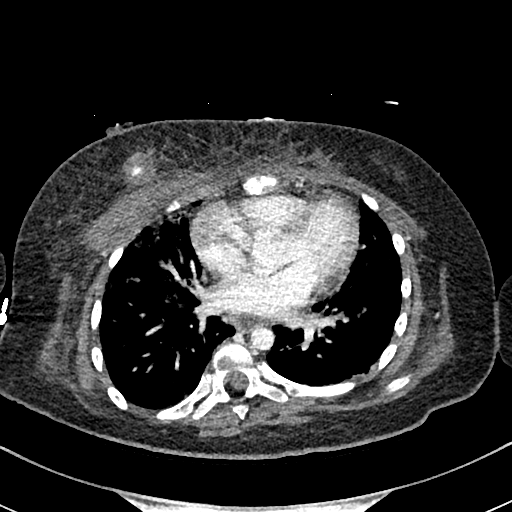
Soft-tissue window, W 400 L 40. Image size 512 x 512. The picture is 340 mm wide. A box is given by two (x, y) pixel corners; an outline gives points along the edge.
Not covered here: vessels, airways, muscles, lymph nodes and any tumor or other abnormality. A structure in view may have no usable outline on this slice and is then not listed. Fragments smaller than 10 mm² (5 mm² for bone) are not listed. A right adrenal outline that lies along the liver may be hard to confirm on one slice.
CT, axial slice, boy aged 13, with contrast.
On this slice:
Vertebral canal: (230, 375)-(245, 388)
Right lung: outline (182, 219) (187, 221) (189, 241) (201, 267) (199, 274) (192, 259) (189, 260) (191, 275) (187, 277) (181, 276) (169, 258) (166, 261) (160, 259) (158, 264) (198, 302) (191, 313) (197, 320) (199, 334) (204, 333) (211, 316) (234, 331) (214, 347) (191, 392) (163, 407) (144, 407) (127, 399) (110, 377) (100, 338) (102, 301) (107, 286) (111, 284) (110, 274) (124, 251) (131, 244) (138, 248) (142, 245) (142, 231) (149, 229) (157, 242) (166, 223) (179, 224) with a hole (159, 323) (163, 324) (160, 329) (145, 335) with a hole (177, 351) (180, 354) (180, 367) (175, 370) (173, 366)
Left lung: outline (362, 204) (385, 224) (401, 269) (401, 303) (389, 342) (367, 370) (341, 381) (323, 385) (293, 381) (275, 371) (266, 358) (274, 344) (273, 327) (301, 329) (303, 339) (299, 345) (306, 350) (315, 334) (319, 336) (324, 328) (333, 327) (338, 320) (344, 323) (349, 320) (342, 311) (325, 315) (316, 311) (314, 306) (340, 289) (363, 247) (359, 240)
Heart: outline (282, 194) (312, 201) (333, 200) (353, 212) (358, 224) (358, 241) (347, 271) (336, 289) (290, 318) (226, 311) (218, 305) (214, 277) (193, 245) (190, 233) (192, 220) (202, 209) (219, 201)
Esophagus: outline (237, 315) (258, 316) (259, 321) (254, 328) (242, 332) (236, 327) (234, 323) (234, 318)
Bone: (91, 300)-(101, 328); (91, 347)-(102, 370); (108, 247)-(122, 267); outline (110, 387) (116, 389) (122, 395) (126, 404) (126, 407) (124, 409) (116, 405) (109, 396) (108, 389); outline (230, 344) (239, 344) (242, 346) (249, 353) (251, 362) (236, 362) (225, 355) (217, 360) (216, 368) (222, 371) (227, 370) (222, 383) (229, 398) (226, 401) (216, 402) (203, 415) (195, 419) (193, 415) (213, 391) (212, 383) (210, 382) (208, 385) (209, 390) (193, 403) (191, 411) (186, 415) (176, 419) (159, 418) (157, 415) (161, 411) (175, 406) (189, 396) (196, 389) (203, 376) (204, 377) (207, 374) (211, 376) (216, 373) (213, 361) (214, 356) (221, 348); (168, 202)-(179, 210); (233, 406)-(247, 418); outline (263, 362) (280, 376) (297, 384) (309, 387) (324, 387) (342, 383) (352, 383) (353, 386) (343, 393) (331, 396) (300, 396) (296, 395) (298, 391) (295, 388) (292, 388) (288, 392) (283, 384) (271, 381) (265, 377) (259, 369) (257, 371) (259, 379) (269, 386) (280, 389) (286, 395) (287, 399) (285, 401) (278, 401) (260, 393) (256, 393) (249, 397) (245, 394) (249, 385) (248, 377) (238, 367) (250, 369) (254, 368) (256, 370); outline (262, 176) (275, 179) (275, 183) (273, 185) (264, 186) (261, 189) (261, 193) (250, 193) (245, 188) (244, 185) (249, 179) (255, 178) (258, 181); (362, 194)-(377, 209); outline (391, 344) (394, 344) (396, 346) (396, 350) (391, 359) (383, 367) (379, 368) (380, 358) (384, 350); (389, 378)-(408, 390); (393, 234)-(404, 253); (395, 313)-(406, 335); (402, 278)-(411, 296)
Body surface (skin): outline (254, 118) (321, 122) (366, 130) (398, 142) (432, 167) (471, 217) (485, 245) (495, 277) (498, 280) (510, 278) (510, 365) (497, 363) (474, 393) (437, 410) (411, 431) (349, 449) (278, 459) (201, 459) (156, 453) (89, 435) (2, 398) (1, 256) (7, 257) (13, 251) (24, 217) (52, 173) (81, 148) (124, 122)